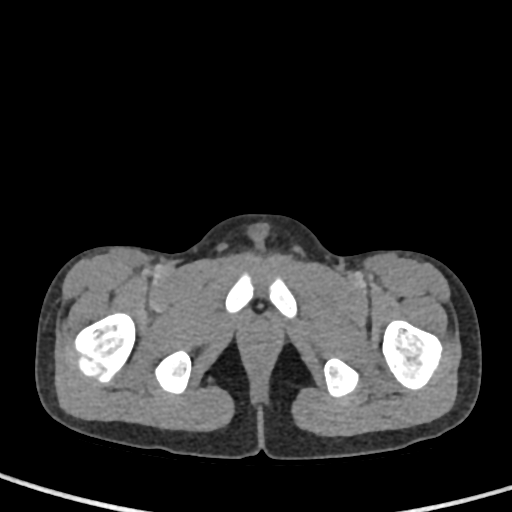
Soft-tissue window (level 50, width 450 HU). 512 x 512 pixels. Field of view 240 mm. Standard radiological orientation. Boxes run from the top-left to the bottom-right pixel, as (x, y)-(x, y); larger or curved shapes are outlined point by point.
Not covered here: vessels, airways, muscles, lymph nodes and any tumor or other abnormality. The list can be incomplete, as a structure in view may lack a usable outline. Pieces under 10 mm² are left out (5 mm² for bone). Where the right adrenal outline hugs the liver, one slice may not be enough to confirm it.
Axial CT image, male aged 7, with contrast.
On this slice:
Upper right femur: outline (115, 314) (125, 314) (130, 317) (135, 331) (135, 338) (123, 364) (108, 381) (104, 382) (94, 375) (88, 376) (82, 372) (79, 367) (79, 360) (85, 355) (77, 349) (75, 342) (78, 335) (85, 328). Prostate gland at outline (256, 317) (267, 318) (273, 324) (274, 334) (270, 340) (266, 342) (253, 342) (247, 338) (245, 333) (246, 324) (249, 320). The rectum is at outline (253, 345) (264, 345) (269, 350) (267, 364) (263, 372) (259, 375) (253, 372) (248, 361) (248, 349). The upper left femur is at outline (394, 321) (403, 321) (434, 335) (441, 345) (437, 366) (427, 382) (421, 387) (410, 388) (400, 383) (391, 371) (382, 351) (384, 332) (387, 326). Remaining bones at outline (178, 351) (183, 351) (187, 354) (189, 357) (191, 368) (185, 388) (180, 393) (173, 393) (165, 390) (160, 385) (155, 374) (155, 370) (165, 358); outline (245, 274) (249, 277) (250, 283) (253, 288) (252, 296) (241, 308) (235, 312) (231, 312) (227, 309) (225, 303) (227, 295) (239, 279); outline (277, 279) (282, 281) (295, 300) (296, 311) (292, 317) (288, 317) (283, 314) (270, 299) (270, 287); outline (332, 358) (336, 358) (343, 362) (351, 368) (358, 376) (355, 387) (351, 391) (341, 396) (332, 395) (329, 392) (326, 383) (324, 367) (326, 363). Body surface (skin): outline (246, 214) (273, 214) (295, 220) (339, 253) (412, 251) (429, 256) (450, 269) (471, 299) (481, 342) (479, 390) (466, 417) (437, 437) (400, 449) (309, 460) (268, 457) (217, 459) (179, 455) (104, 441) (74, 431) (56, 420) (46, 410) (38, 394) (35, 350) (44, 298) (64, 265) (82, 252) (102, 246) (181, 250) (219, 223).